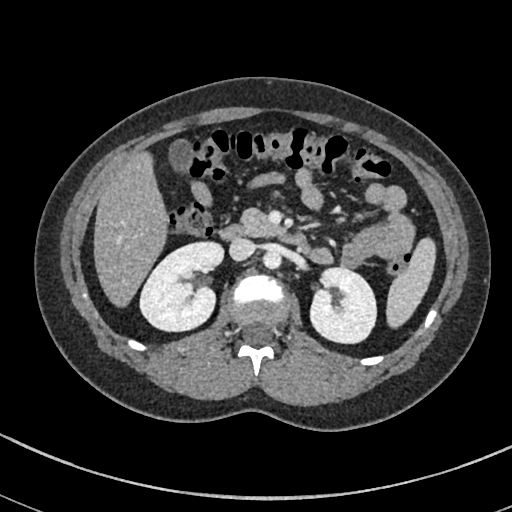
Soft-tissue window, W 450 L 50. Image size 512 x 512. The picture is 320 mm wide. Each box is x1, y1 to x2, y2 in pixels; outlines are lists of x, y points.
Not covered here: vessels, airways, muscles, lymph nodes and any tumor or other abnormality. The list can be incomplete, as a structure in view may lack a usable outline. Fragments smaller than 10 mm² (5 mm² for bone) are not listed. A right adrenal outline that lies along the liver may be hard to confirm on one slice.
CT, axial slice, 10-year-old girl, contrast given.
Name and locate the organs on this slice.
- Liver: outline [148, 150, 165, 209, 166, 237, 134, 295, 125, 307, 120, 308, 108, 299, 96, 273, 93, 255, 96, 212, 101, 194, 119, 169, 137, 152]
- Right kidney: outline [200, 241, 216, 242, 224, 251, 220, 263, 198, 269, 187, 279, 198, 287, 206, 286, 213, 290, 216, 298, 213, 311, 203, 323, 192, 329, 179, 332, 160, 330, 151, 325, 140, 311, 139, 297, 142, 288, 155, 267, 168, 254, 181, 246]
- Gallbladder: outline [177, 138, 185, 138, 191, 143, 191, 159, 187, 169, 182, 173, 175, 172, 170, 168, 167, 155, 168, 146, 173, 140]
- Large intestine: outline [188, 201, 197, 201, 201, 203, 212, 214, 215, 227, 214, 233, 211, 237, 200, 238, 169, 233, 169, 209, 179, 202]; outline [295, 124, 318, 135, 342, 134, 355, 145, 373, 149, 379, 157, 395, 166, 395, 175, 389, 179, 373, 178, 356, 183, 352, 178, 352, 167, 346, 161, 336, 161, 335, 170, 324, 174, 307, 166, 289, 169, 280, 159, 260, 163, 252, 157, 243, 161, 231, 149, 222, 156, 228, 174, 226, 183, 216, 184, 205, 175, 196, 178, 188, 173, 193, 143, 208, 137, 217, 128, 231, 132, 284, 132]; outline [409, 251, 411, 252, 411, 257, 406, 270, 392, 277, 389, 277, 385, 272, 387, 262, 391, 258]
- Small intestine: outline [195, 179, 202, 180, 207, 185, 212, 195, 213, 204, 210, 207, 197, 200, 193, 196, 190, 189, 190, 182]; outline [276, 170, 285, 174, 286, 180, 284, 183, 268, 184, 253, 189, 247, 188, 245, 186, 249, 180, 257, 174, 266, 171]; outline [305, 167, 309, 168, 312, 171, 312, 182, 325, 199, 324, 204, 319, 211, 314, 211, 310, 209, 302, 202, 301, 190, 294, 182, 295, 173, 301, 168]; outline [319, 247, 325, 247, 330, 250, 334, 260, 332, 264, 318, 264, 309, 260, 306, 257, 315, 248]; outline [373, 182, 384, 186, 394, 184, 403, 188, 407, 204, 400, 212, 410, 217, 417, 228, 410, 249, 386, 260, 374, 254, 353, 269, 340, 264, 342, 244, 360, 228, 386, 218, 386, 213, 381, 206, 369, 203, 364, 198, 366, 187]
- Duodenum: outline [234, 222, 243, 225, 245, 236, 237, 237, 230, 240, 223, 239, 220, 235, 220, 230]; outline [296, 230, 300, 230, 303, 232, 311, 248, 310, 251, 306, 254, 303, 253, 299, 246, 280, 241, 278, 239, 280, 236, 291, 232, 294, 233]
- Pancreas: outline [251, 207, 259, 210, 271, 222, 285, 228, 287, 231, 276, 236, 248, 236, 246, 234, 246, 226, 240, 221, 240, 216, 244, 210]
- Spinal canal: outline [254, 321, 264, 322, 268, 324, 272, 330, 272, 338, 270, 342, 262, 347, 254, 347, 249, 345, 242, 338, 242, 331, 244, 327, 247, 324]
- Left kidney: outline [329, 267, 346, 268, 358, 273, 373, 291, 377, 308, 375, 323, 370, 333, 360, 342, 332, 341, 318, 333, 310, 322, 309, 309, 313, 295, 318, 288, 324, 287, 319, 279, 322, 271] with a hole [330, 286, 340, 288, 341, 302, 338, 306, 333, 306, 330, 302, 331, 294, 325, 289]
- Spleen: outline [425, 236, 429, 236, 435, 244, 436, 259, 431, 281, 413, 314, 400, 327, 392, 329, 386, 321, 388, 290, 393, 280, 408, 270, 414, 248]
- Skeleton: x1=128 y1=340 x2=144 y2=349; outline [257, 275, 263, 275, 266, 276, 269, 280, 274, 280, 276, 284, 281, 288, 281, 293, 283, 296, 278, 301, 270, 301, 262, 298, 246, 301, 243, 303, 237, 303, 234, 299, 234, 292, 240, 282, 249, 276]; outline [243, 345, 248, 345, 257, 350, 269, 346, 273, 351, 273, 357, 270, 358, 265, 355, 263, 356, 260, 361, 258, 372, 257, 374, 255, 374, 252, 359, 248, 355, 238, 355, 239, 350]; x1=361 y1=356 x2=382 y2=365; x1=425 y1=310 x2=435 y2=327
- Outer skin contour: outline [247, 76, 318, 82, 385, 108, 435, 144, 460, 171, 479, 202, 489, 236, 491, 272, 487, 301, 477, 333, 460, 362, 430, 393, 389, 419, 355, 429, 318, 431, 253, 412, 197, 423, 149, 417, 116, 403, 93, 387, 63, 356, 46, 327, 34, 281, 36, 234, 48, 198, 69, 166, 97, 138, 134, 112, 185, 90]